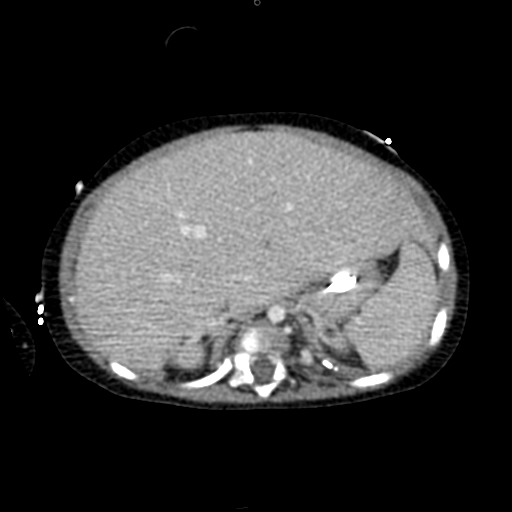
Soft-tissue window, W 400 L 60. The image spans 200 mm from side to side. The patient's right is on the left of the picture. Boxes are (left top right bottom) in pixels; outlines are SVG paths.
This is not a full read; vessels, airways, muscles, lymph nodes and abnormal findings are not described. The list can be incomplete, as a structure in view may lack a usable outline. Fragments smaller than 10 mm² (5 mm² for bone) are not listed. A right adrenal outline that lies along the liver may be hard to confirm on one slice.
Transverse CT slice, girl under 2 years old, contrast-enhanced.
Outlined structures:
The liver is at outline M243 131L301 134L365 160L403 181L415 193L425 212L437 261L422 243L405 238L391 253L332 269L243 319L236 318L228 308L221 310L174 346L163 363L162 378L142 375L99 352L87 338L78 318L75 265L86 231L105 195L131 171L188 144Z. Right kidney: outline M183 343L201 344L204 347V360L201 367L198 369L181 370L176 369L169 364L172 354L176 348Z. Right adrenal gland at outline M227 310L231 314L230 316L225 321V324L221 330L210 342L204 345V343L211 335L209 333L202 335L195 341H186V339L193 333Z. Spinal canal: (249 353 276 379). The left adrenal gland is at outline M297 303H303L310 306L321 316L338 327L339 331H336L331 328H328L326 330V334L332 344L330 346L317 335L314 328L312 317L309 314L295 307Z. The stomach is at outline M371 260L376 261L379 266L381 281L375 291L344 319L338 322L332 321L310 304L298 300L301 291L317 279L341 268Z. Left kidney at (331 333 351 356). Spleen: outline M406 241L420 245L432 265L436 279L433 316L426 334L405 359L386 368L372 370L360 357L343 326L393 275L401 246Z. The skeleton is at (111 362 135 378); outline M227 358L231 363V367L214 382L200 387H191L186 385L212 374Z; outline M253 329L257 334L256 338L258 343L257 349L249 354V370L253 377V380L250 383L242 382L236 385H232L230 383L231 380L242 373L241 371L238 373V369L234 361L235 356L239 353L246 351L242 345V341L245 335Z; outline M275 360H279L281 362L284 369V376L276 383L275 386L266 396H262L256 390V387L264 386L275 381L274 373L277 366Z; (353 373 389 386); (430 310 446 343); (438 244 449 269). The outer skin contour is at outline M251 111L304 112L366 130L388 143L445 201L465 241L470 282L462 334L441 369L416 387L357 403L306 409L206 410L141 401L112 393L76 372L43 341L26 344L22 330L33 316L46 242L79 186L119 149L154 128L190 117Z.